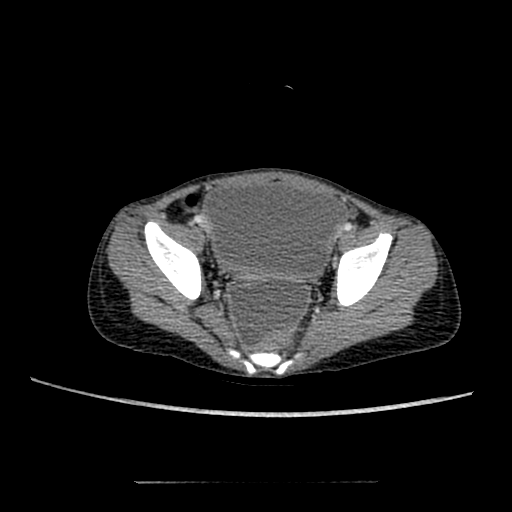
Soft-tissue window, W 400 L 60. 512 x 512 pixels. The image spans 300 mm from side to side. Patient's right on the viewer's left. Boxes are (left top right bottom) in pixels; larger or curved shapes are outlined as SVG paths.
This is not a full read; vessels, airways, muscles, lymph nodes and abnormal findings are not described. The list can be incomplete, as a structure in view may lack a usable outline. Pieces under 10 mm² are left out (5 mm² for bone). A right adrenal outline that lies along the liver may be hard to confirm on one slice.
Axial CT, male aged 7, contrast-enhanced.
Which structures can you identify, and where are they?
| Organ or tissue | Where |
|---|---|
| Large intestine | outline M192 192L196 193L199 196V208L193 213H188L182 209L180 203L182 197L185 194Z |
| Urinary bladder | outline M274 181L324 192L347 208V217L335 235L327 265L316 277L233 271L223 268L216 260L203 214L208 191L216 186Z |
| Rectum | outline M233 276L295 279L308 283L310 295L306 310L286 344L266 350H251L241 346L234 330L227 299L228 284Z |
| Bones | outline M151 221L156 223L167 236L188 249L196 257L200 268L201 281L200 292L196 298L190 299L181 293L152 258L145 236V226Z; (244 361 255 373); outline M257 353H273L276 354L280 358V360L271 366L261 365L254 362L251 358V355Z; (276 361 291 373); outline M381 233H388L392 238L385 261L374 284L357 301L346 306L342 305L337 297V271L341 257L359 252L367 245L373 243Z |
| Skin surface | outline M253 168H284L320 176L409 214L424 224L442 248L455 280L460 321L454 335L444 344L425 351L340 371L284 379L223 375L168 357L127 349L106 339L91 320L87 287L94 255L112 218L132 202L201 176Z |